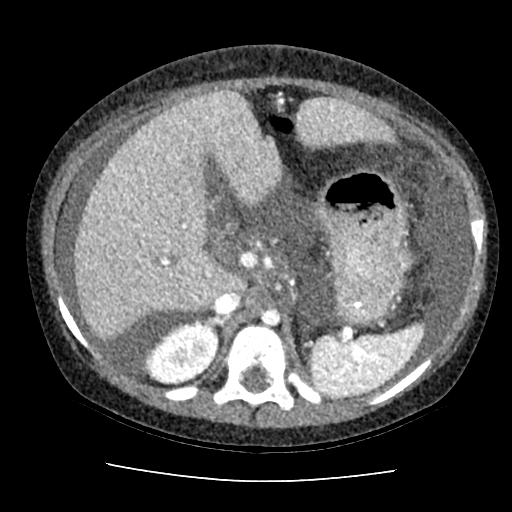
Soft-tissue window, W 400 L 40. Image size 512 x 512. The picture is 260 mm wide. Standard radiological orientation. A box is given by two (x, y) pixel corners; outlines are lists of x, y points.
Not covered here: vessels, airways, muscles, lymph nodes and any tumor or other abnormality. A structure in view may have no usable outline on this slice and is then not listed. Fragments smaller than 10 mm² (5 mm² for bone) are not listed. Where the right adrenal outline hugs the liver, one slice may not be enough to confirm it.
Axial CT image, male aged 4, contrast-enhanced.
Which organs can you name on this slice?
Spinal canal, liver, spleen, stomach, large intestine, right adrenal gland and right kidney.
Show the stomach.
Outline (361, 168) (381, 171) (399, 190) (410, 250) (410, 273) (403, 293) (393, 312) (373, 326) (350, 324) (336, 311) (328, 242) (310, 221) (324, 184) (334, 176).
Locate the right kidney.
Outline (186, 323) (198, 323) (213, 329) (218, 339) (215, 355) (200, 373) (186, 381) (172, 383) (153, 379) (144, 366) (147, 353) (171, 330).
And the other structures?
- Spinal canal: (245, 370)-(264, 390)
- Liver: outline (216, 90) (235, 90) (243, 96) (261, 134) (273, 145) (282, 169) (281, 179) (273, 193) (263, 202) (248, 207) (236, 195) (212, 154) (208, 152) (206, 155) (205, 249) (220, 268) (245, 282) (245, 290) (219, 293) (208, 312) (193, 313) (169, 308) (152, 311) (118, 336) (101, 339) (90, 330) (82, 313) (72, 265) (76, 229) (90, 190) (108, 160) (147, 121) (179, 102); outline (309, 97) (335, 98) (371, 112) (392, 128) (396, 143) (356, 143) (311, 150) (306, 148) (294, 129) (293, 118) (302, 101)
- Spleen: outline (420, 319) (424, 323) (424, 335) (419, 346) (406, 364) (378, 387) (346, 398) (328, 397) (315, 388) (310, 356) (312, 345) (319, 336) (331, 334) (339, 342) (346, 342) (366, 334) (393, 332)
- Large intestine: (264, 112)-(293, 138)
- Right adrenal gland: (203, 315)-(230, 327)
- Bones: outline (60, 298) (75, 322) (86, 345) (75, 336) (66, 323) (60, 310); (166, 387)-(196, 400); outline (251, 326) (271, 330) (281, 342) (285, 363) (283, 382) (293, 400) (293, 404) (288, 409) (271, 400) (252, 404) (241, 398) (229, 399) (222, 403) (217, 403) (214, 399) (215, 394) (226, 385) (228, 380) (230, 370) (227, 359) (237, 335) with a hole (257, 362) (262, 363) (273, 381) (266, 390) (253, 394) (247, 391) (238, 380) (242, 370); (288, 374)-(320, 403); outline (428, 360) (429, 363) (424, 370) (403, 389) (380, 402) (371, 403) (375, 398) (393, 387); (471, 220)-(483, 249)
- Skin surface: outline (252, 44) (298, 46) (332, 53) (369, 66) (406, 86) (443, 114) (464, 137) (483, 168) (493, 197) (499, 239) (497, 275) (487, 318) (469, 361) (455, 384) (439, 401) (396, 423) (356, 437) (299, 447) (241, 447) (195, 441) (144, 427) (92, 403) (69, 384) (50, 351) (36, 311) (26, 254) (28, 211) (40, 171) (62, 135) (102, 98) (150, 70) (193, 54)